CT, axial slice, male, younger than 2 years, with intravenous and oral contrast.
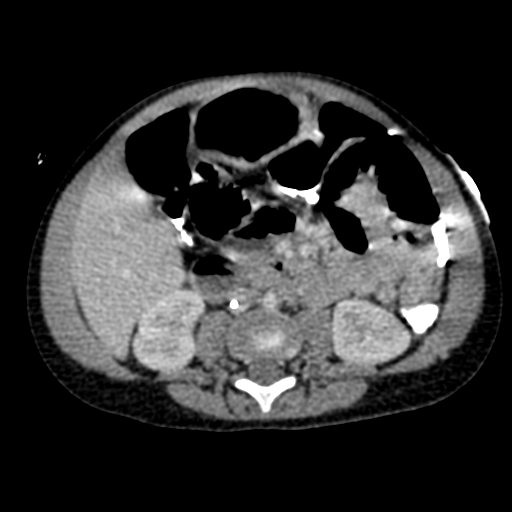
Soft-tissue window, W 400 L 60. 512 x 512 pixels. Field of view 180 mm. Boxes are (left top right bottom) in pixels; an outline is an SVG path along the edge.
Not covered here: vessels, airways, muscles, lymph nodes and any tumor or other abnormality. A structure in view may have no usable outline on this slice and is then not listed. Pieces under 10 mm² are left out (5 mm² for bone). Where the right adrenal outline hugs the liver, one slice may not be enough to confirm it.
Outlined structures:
[{"structure": "liver", "location": ["outline M117 143L121 144V159L127 176L151 201L154 210L175 235L184 267L182 283L149 304L136 318L125 359L115 357L88 323L76 291L71 263L72 237L82 198L98 164Z"]},
{"structure": "large intestine", "location": ["outline M178 104H185L190 109L187 156L191 180L186 220L193 240L191 246L184 242L157 208L153 197L135 182L127 168L124 153L125 140L135 127Z", "outline M327 99L348 104L375 118L389 130L356 139L331 158L319 187L316 204L308 205L267 189L245 187L234 180L236 174L269 161L302 139L314 125L319 104Z", "(400 302 437 332)", "(432 220 447 267)"]},
{"structure": "right kidney", "location": ["outline M183 290L198 293L204 303L203 311L193 331L195 339L193 355L185 365L176 369L156 370L147 367L136 358L132 350V341L139 322L143 314L155 303Z"]},
{"structure": "small intestine", "location": ["outline M387 134L400 137L414 153L439 200L441 213L430 225L436 246L434 263L440 269L445 268L441 297L436 301L403 306L350 293L327 307L310 308L302 303L300 292L311 282L313 267L307 258L295 255L290 240H280L270 252L231 253L202 238L190 220L188 210L193 163L199 155L241 166L242 169L233 173L231 178L242 188L262 190L314 207L321 200L322 184L333 158L353 142Z"]},
{"structure": "duodenum", "location": ["outline M207 251L223 252L248 265L264 263L274 258L302 259L309 263L311 277L308 283L294 290L262 285L243 290L222 302L212 301L195 289L189 279L192 262Z"]},
{"structure": "stomach", "location": ["outline M246 84L264 85L296 94L307 103L310 111V125L304 134L272 156L252 165H241L210 155L198 149L192 141V121L198 107L224 89Z"]},
{"structure": "pancreas", "location": ["(236 254 268 263)"]},
{"structure": "left kidney", "location": ["outline M347 299L370 302L391 313L409 334L407 347L395 357L384 361L355 362L339 357L332 344V319L338 303Z"]},
{"structure": "bones", "location": ["outline M287 377H293L295 380L294 384L291 387L280 392L272 400L267 411H264L262 409L259 402L251 394L237 387L235 384L236 381L239 379H247L260 386H270L281 379Z"]},
{"structure": "skin surface", "location": ["outline M259 70L316 72L358 86L395 108L456 163L465 185L489 224L501 271L503 301L497 335L483 364L467 383L445 399L411 411L309 429L227 432L176 429L149 425L86 404L58 382L40 356L26 310L28 261L42 215L76 158L117 116L158 90L193 78Z"]}]